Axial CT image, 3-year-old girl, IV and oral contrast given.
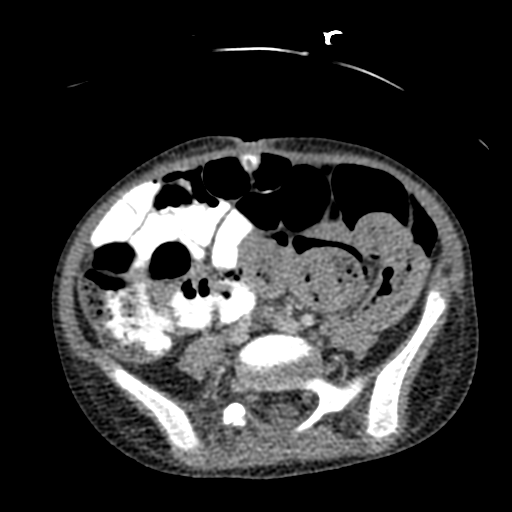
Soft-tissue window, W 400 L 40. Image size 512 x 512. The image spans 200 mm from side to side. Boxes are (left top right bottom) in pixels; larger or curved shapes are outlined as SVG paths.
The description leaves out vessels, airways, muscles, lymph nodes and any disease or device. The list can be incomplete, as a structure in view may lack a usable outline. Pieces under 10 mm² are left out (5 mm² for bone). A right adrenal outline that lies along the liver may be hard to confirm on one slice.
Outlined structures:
The small intestine is at outline M233 152L345 159L371 164L398 175L416 187L435 211L441 235L434 259L429 262L407 240L403 229L383 216L369 218L355 234L345 236L288 233L284 230L253 232L242 239L238 258L245 279L255 291L256 301L238 320L222 325L215 312L208 267L179 239H163L146 255L123 242L102 247L90 244V235L105 212L138 185L180 166Z. The large intestine is at outline M166 243L180 244L204 268L213 321L204 329L178 336L168 352L157 359L133 361L115 357L100 342L82 309L78 294L82 264L94 251L117 247L146 259Z; outline M375 220L394 225L427 267L425 285L413 307L384 331L368 333L338 327L321 313L300 304L287 290L281 297L265 302L244 268L241 249L244 240L250 236L353 238Z. Bones: outline M118 369L123 370L179 408L187 419L196 443L187 448L176 444L171 439V435L155 413L143 401L118 382L114 375Z; (223 403 245 425); outline M270 335H283L301 339L309 347L306 351L307 355L302 354L295 359H289L287 361L273 363L271 365L259 366L249 364L242 360L240 353L248 344L258 338Z; outline M317 379L327 385L334 387L341 392L345 391L351 384H354L356 382L360 384L359 389L355 395L340 409L324 412L318 419L310 425L300 429V426L311 416L319 405L320 397L317 391L313 388L307 387V383Z; outline M431 292L438 293V296L443 300L444 307L418 346L401 380L397 396L395 430L377 437L367 430L370 424L368 416L376 380L386 365L403 350L416 332Z. Skin surface: outline M210 136L258 141L325 138L351 144L412 174L447 205L463 231L471 256L479 343L471 384L457 410L440 429L392 455L337 469L275 479H206L166 473L135 461L109 443L86 418L66 380L52 325V284L60 255L84 213L123 176L175 146Z.